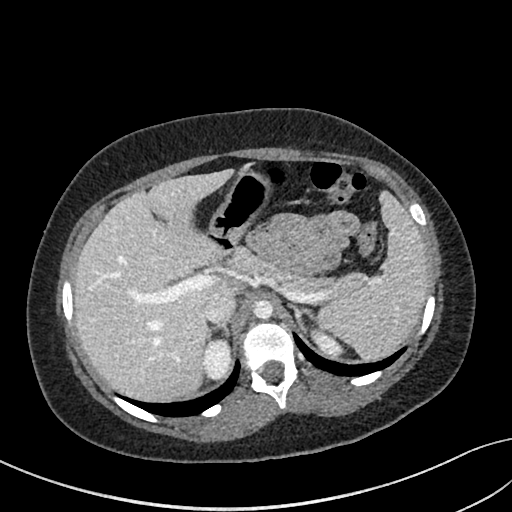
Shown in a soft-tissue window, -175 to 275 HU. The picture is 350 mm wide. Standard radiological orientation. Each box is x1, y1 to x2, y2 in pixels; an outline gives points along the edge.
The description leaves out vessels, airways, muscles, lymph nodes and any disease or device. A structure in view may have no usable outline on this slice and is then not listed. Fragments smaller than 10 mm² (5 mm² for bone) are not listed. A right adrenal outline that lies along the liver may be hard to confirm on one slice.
Axial CT image, 10 y, female, with contrast.
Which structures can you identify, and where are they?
Spinal canal: outline [268, 361, 279, 361, 283, 364, 284, 373, 281, 380, 272, 382, 266, 380, 263, 377, 262, 370, 265, 363]. The right lung is at outline [236, 367, 238, 368, 237, 378, 229, 392, 226, 393, 216, 403, 210, 405, 206, 409, 198, 413, 194, 413, 191, 415, 161, 415, 159, 413, 153, 413, 137, 405, 137, 403, 142, 402, 146, 404, 173, 404, 175, 402, 189, 402, 197, 398, 203, 398, 207, 394, 217, 390, 224, 385, 232, 375]. Left lung at outline [298, 339, 314, 354, 330, 362, 346, 364, 348, 366, 357, 366, 359, 364, 375, 364, 396, 354, 398, 355, 388, 365, 380, 369, 376, 369, 374, 371, 363, 373, 360, 375, 340, 375, 337, 373, 333, 373, 327, 369, 317, 367, 300, 350, 297, 343]. Liver: outline [229, 168, 233, 169, 229, 178, 199, 200, 191, 215, 193, 227, 220, 253, 164, 287, 137, 295, 144, 304, 158, 304, 172, 302, 225, 278, 239, 284, 236, 291, 215, 296, 202, 307, 207, 319, 200, 359, 203, 380, 195, 391, 174, 399, 150, 401, 124, 395, 96, 369, 74, 324, 80, 252, 101, 220, 126, 197, 138, 191, 147, 193, 161, 182, 178, 176]. Spleen at outline [384, 190, 401, 204, 417, 226, 427, 254, 428, 283, 423, 309, 406, 340, 381, 357, 365, 359, 325, 327, 318, 315, 327, 304, 355, 294, 382, 277, 390, 236, 379, 201]. The stomach is at outline [250, 169, 261, 172, 268, 179, 273, 190, 271, 199, 239, 241, 231, 241, 210, 233, 209, 225, 212, 217, 233, 181, 241, 172]. The pancreas is at outline [238, 246, 244, 246, 255, 256, 270, 265, 301, 278, 332, 279, 353, 273, 361, 273, 368, 277, 369, 282, 366, 286, 353, 293, 325, 302, 328, 295, 327, 290, 310, 293, 289, 291, 279, 287, 264, 275, 250, 276, 235, 269, 229, 261]. The duodenum is at outline [206, 234, 230, 242, 234, 245, 234, 247, 229, 253, 226, 254, 215, 242, 208, 238]. Small intestine at outline [340, 209, 354, 214, 358, 222, 349, 244, 341, 254, 339, 264, 330, 271, 313, 275, 294, 272, 264, 259, 246, 243, 249, 234, 273, 214, 290, 213, 314, 217]. The large intestine is at outline [272, 165, 279, 166, 289, 173, 289, 176, 286, 181, 277, 186, 272, 183, 266, 173, 266, 169]; outline [314, 161, 340, 162, 355, 168, 366, 175, 369, 184, 363, 191, 355, 193, 346, 203, 337, 205, 312, 185, 309, 171, 310, 166]; outline [372, 219, 375, 219, 378, 222, 377, 241, 372, 251, 366, 257, 362, 257, 357, 248, 356, 235, 360, 225, 363, 222]. The right adrenal gland is at x1=208 y1=324 x2=229 y2=340. Left adrenal gland: outline [287, 303, 293, 303, 311, 309, 314, 312, 317, 321, 326, 330, 321, 329, 304, 312, 302, 312, 300, 316, 307, 334, 304, 332, 297, 323, 293, 309, 288, 307, 286, 304]. Right kidney at outline [215, 338, 221, 338, 226, 340, 229, 344, 231, 351, 231, 364, 226, 374, 220, 379, 211, 379, 206, 374, 203, 367, 203, 355, 206, 346, 210, 341]. Left kidney at outline [310, 328, 320, 330, 334, 337, 342, 345, 344, 349, 343, 352, 340, 355, 334, 356, 322, 351, 311, 339, 309, 334]. Skeleton at outline [66, 282, 70, 286, 72, 296, 72, 313, 70, 319, 66, 317, 62, 303, 62, 292, 64, 284]; outline [114, 398, 119, 398, 144, 410, 152, 415, 156, 420, 148, 421, 127, 412, 116, 402]; x1=203 y1=405 x2=220 y2=416; outline [260, 324, 279, 326, 289, 335, 292, 342, 293, 360, 297, 372, 295, 379, 285, 394, 285, 406, 282, 408, 274, 397, 268, 393, 256, 391, 251, 385, 252, 370, 247, 363, 248, 359, 245, 354, 244, 341, 250, 330] with a hole [268, 359, 279, 360, 285, 367, 284, 380, 276, 387, 267, 385, 254, 371]; outline [375, 372, 380, 372, 380, 374, 369, 383, 364, 385, 356, 385, 351, 382, 355, 378]; outline [414, 204, 417, 204, 421, 209, 424, 215, 425, 223, 419, 223, 412, 216, 410, 207]; outline [430, 297, 434, 299, 433, 313, 429, 324, 422, 332, 421, 328, 423, 315, 426, 304]. Outer skin contour: outline [254, 108, 303, 108, 351, 122, 403, 156, 438, 190, 459, 224, 475, 281, 473, 325, 461, 365, 441, 391, 395, 423, 357, 441, 315, 453, 243, 463, 175, 463, 130, 457, 95, 445, 73, 432, 52, 411, 38, 383, 28, 345, 28, 287, 48, 220, 78, 171, 115, 140, 179, 118].